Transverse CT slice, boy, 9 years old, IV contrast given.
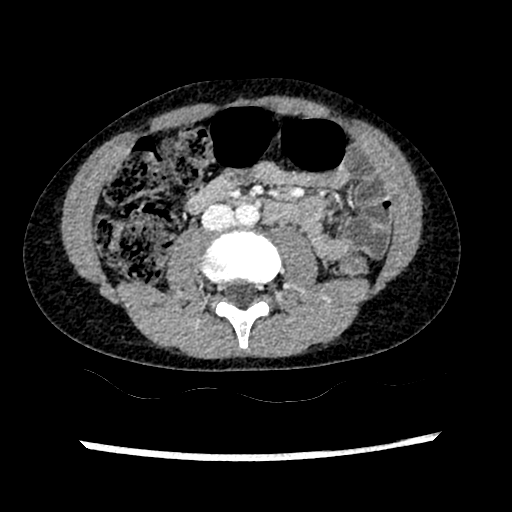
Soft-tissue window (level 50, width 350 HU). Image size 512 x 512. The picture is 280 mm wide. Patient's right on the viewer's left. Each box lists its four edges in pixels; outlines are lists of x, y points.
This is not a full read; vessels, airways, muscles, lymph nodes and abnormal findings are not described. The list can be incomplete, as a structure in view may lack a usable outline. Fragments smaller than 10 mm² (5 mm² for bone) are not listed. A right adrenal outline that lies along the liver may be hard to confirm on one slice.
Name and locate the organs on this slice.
[{"structure": "large bowel", "location": ["outline (237, 105) (256, 105) (286, 116) (336, 121) (345, 130) (347, 138) (342, 162) (329, 170) (302, 169) (285, 157) (275, 141) (255, 164) (248, 167) (234, 168) (211, 162) (195, 185) (177, 187) (170, 193) (153, 196) (157, 204) (168, 212) (174, 227) (174, 241) (161, 280) (155, 284) (132, 282) (108, 267) (96, 250) (93, 225) (96, 216) (109, 208) (102, 197) (104, 184) (123, 153) (142, 135) (150, 135) (160, 142) (186, 126) (205, 125) (219, 111)", "left=333, top=249, right=369, bottom=276"]},
{"structure": "small bowel", "location": ["outline (351, 138) (358, 142) (378, 169) (391, 200) (390, 240) (385, 255) (379, 260) (358, 248) (348, 247) (324, 268) (311, 241) (300, 228) (291, 224) (264, 226) (261, 223) (265, 199) (282, 193) (296, 198) (318, 195) (329, 203) (322, 229) (334, 237) (344, 218) (358, 215) (354, 197) (360, 180) (356, 177) (337, 190) (323, 186) (253, 182) (235, 188) (230, 195) (235, 199) (252, 194) (256, 196) (255, 202) (234, 207) (215, 202) (194, 215) (183, 209) (194, 194) (225, 168) (247, 169) (260, 161) (270, 160) (290, 172) (334, 170) (343, 164)"]},
{"structure": "bone", "location": ["outline (233, 232) (251, 232) (262, 236) (275, 248) (279, 257) (279, 269) (268, 281) (256, 282) (244, 277) (214, 280) (205, 273) (204, 268) (209, 263) (207, 255) (211, 245) (222, 235)", "outline (221, 302) (230, 304) (239, 310) (243, 311) (247, 310) (258, 302) (264, 302) (267, 305) (267, 313) (257, 317) (253, 321) (249, 329) (247, 345) (245, 347) (242, 347) (240, 345) (236, 331) (230, 321) (226, 317) (219, 315) (216, 312) (216, 307)"]},
{"structure": "body surface (skin)", "location": ["outline (250, 78) (300, 80) (347, 96) (394, 126) (423, 154) (447, 192) (459, 232) (457, 275) (444, 306) (419, 332) (390, 349) (350, 361) (299, 369) (168, 369) (105, 355) (64, 334) (36, 303) (23, 263) (28, 222) (49, 181) (84, 143) (140, 104) (196, 82)"]}]